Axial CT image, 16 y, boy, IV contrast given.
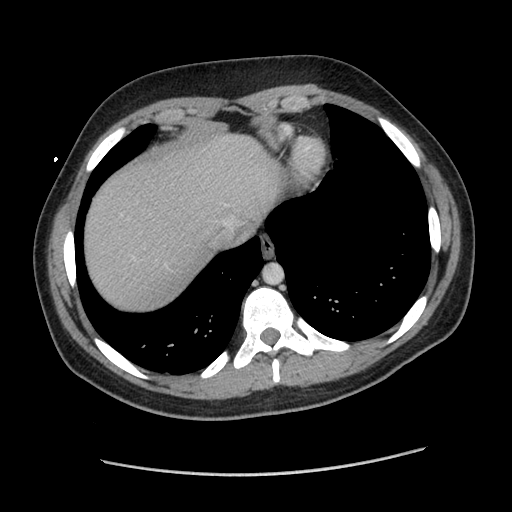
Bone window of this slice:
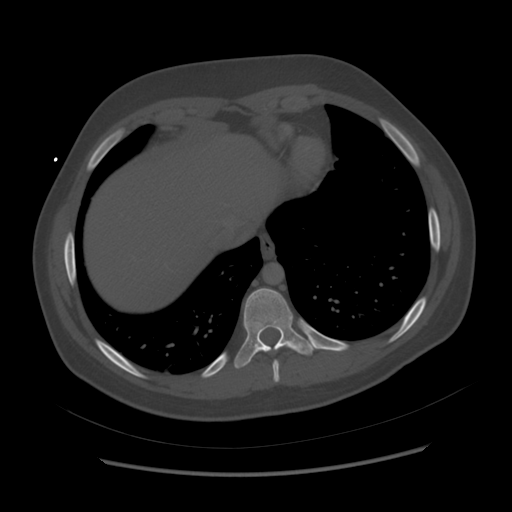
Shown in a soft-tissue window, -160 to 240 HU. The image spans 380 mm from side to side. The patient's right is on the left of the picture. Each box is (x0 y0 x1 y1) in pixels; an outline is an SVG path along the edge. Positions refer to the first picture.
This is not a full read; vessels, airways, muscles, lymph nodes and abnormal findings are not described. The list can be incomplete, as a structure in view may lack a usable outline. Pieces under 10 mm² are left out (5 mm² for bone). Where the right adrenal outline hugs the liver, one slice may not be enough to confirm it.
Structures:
The spinal canal is at (261 328 279 344). Right lung at outline M145 124L155 128L144 147L101 182L85 212L81 238L83 265L101 299L114 310L126 314L156 312L179 298L219 254L239 246L248 251H259V271L241 298L229 340L211 362L187 373L143 367L113 347L89 319L78 288L74 233L88 180L119 142Z. Left lung at outline M327 104L344 108L383 132L415 171L427 207L429 272L420 292L392 325L380 333L352 341L325 335L296 310L288 292L284 268L266 230V219L277 207L314 192L334 168L337 157L332 152L330 119L324 108Z. Heart at (275 125 327 186). Esophagus: (261 237 272 252). The liver is at outline M214 132L245 135L257 141L282 168L281 193L247 239L216 250L169 302L149 310H125L114 306L94 285L85 258L86 221L96 194L111 176L138 156L191 135Z. The bones are at (63 233 75 285); outline M119 129H123V133L119 139L91 169H88L87 165L89 159L97 147L108 136Z; outline M96 340L103 342L116 351L145 377L136 376L117 366L104 355L98 347Z; outline M223 353L226 355V362L223 367L213 375L203 377L202 373Z; outline M260 288H269L281 295L292 314L291 327L303 338L308 339L298 325L300 319L320 334L343 342L347 347L337 352L315 348L310 354L299 353L285 345L275 350L273 347L280 333L274 327H267L259 336L271 349L260 350L247 364L235 367L234 360L247 335L244 327L246 300L251 293Z; (272 360 279 382); outline M380 119L390 123L407 138L418 155V165L411 162L388 135L383 128Z; outline M423 297L425 298V305L420 316L405 332L393 341H389L390 338L400 328L404 317L413 305Z; (428 208 440 250). Skin surface: outline M293 54L333 58L363 71L431 133L454 164L469 198L475 234L471 289L461 320L445 339L380 382L310 409L228 421H198L144 411L108 395L75 374L64 362L48 329L36 288L33 263L36 227L66 158L85 124L103 101L141 76L199 62Z.